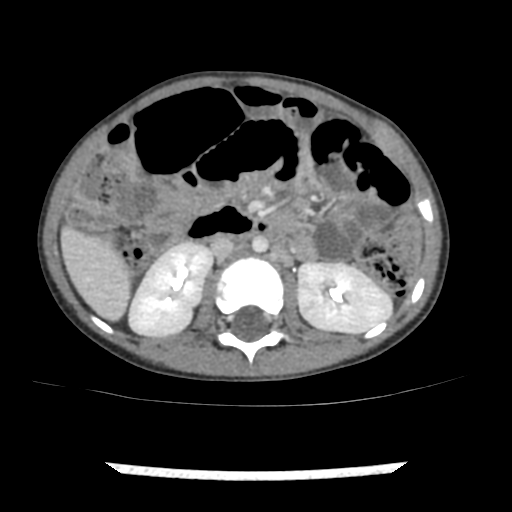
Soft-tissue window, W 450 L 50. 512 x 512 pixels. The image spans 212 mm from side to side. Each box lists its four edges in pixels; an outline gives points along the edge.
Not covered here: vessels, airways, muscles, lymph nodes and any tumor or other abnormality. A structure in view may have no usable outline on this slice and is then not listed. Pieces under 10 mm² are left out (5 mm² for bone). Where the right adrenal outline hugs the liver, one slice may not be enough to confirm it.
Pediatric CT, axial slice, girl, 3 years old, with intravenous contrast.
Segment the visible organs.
The spinal canal is at outline (245, 305) (252, 305) (259, 308) (269, 322) (268, 330) (259, 339) (251, 342) (239, 339) (231, 330) (231, 323) (234, 314) (238, 309). Liver: outline (63, 225) (102, 241) (123, 264) (129, 279) (129, 296) (120, 319) (113, 320) (101, 316) (75, 287) (62, 255). Duodenum at outline (221, 203) (229, 203) (245, 212) (262, 218) (268, 221) (272, 225) (272, 228) (267, 232) (253, 235) (243, 240) (230, 239) (225, 236) (219, 236) (211, 241) (185, 239) (183, 237) (184, 228) (195, 215). Small intestine at outline (276, 116) (306, 132) (330, 116) (344, 116) (355, 123) (393, 159) (411, 183) (412, 209) (401, 211) (386, 224) (365, 234) (348, 261) (298, 261) (282, 242) (271, 240) (269, 235) (274, 223) (266, 217) (290, 202) (292, 196) (266, 182) (245, 208) (223, 200) (196, 211) (183, 225) (180, 240) (152, 257) (139, 235) (161, 205) (162, 193) (156, 176) (173, 176) (186, 170) (248, 118). Large intestine: outline (233, 83) (254, 83) (306, 97) (318, 104) (324, 114) (315, 125) (302, 129) (279, 114) (251, 116) (246, 112) (234, 130) (184, 168) (170, 174) (153, 173) (159, 189) (159, 202) (137, 233) (137, 239) (149, 259) (143, 271) (133, 277) (107, 241) (66, 221) (64, 212) (74, 180) (104, 135) (118, 121) (125, 119) (131, 127) (132, 115) (138, 110) (193, 88) (220, 86) (235, 94) (230, 85); outline (408, 212) (415, 213) (421, 220) (422, 253) (413, 283) (404, 296) (397, 298) (356, 262) (355, 255) (362, 241) (369, 234). The right kidney is at outline (183, 242) (203, 244) (213, 254) (213, 263) (203, 283) (201, 300) (193, 308) (193, 318) (179, 333) (160, 337) (139, 335) (128, 325) (134, 293) (152, 263) (163, 252). The left kidney is at outline (310, 262) (346, 263) (362, 271) (391, 298) (390, 316) (354, 334) (311, 325) (303, 318) (298, 306) (298, 267). Bones at left=92, top=317, right=111, bottom=332; outline (247, 258) (256, 258) (266, 262) (276, 272) (281, 282) (283, 300) (277, 314) (267, 313) (254, 304) (245, 304) (231, 313) (224, 313) (217, 305) (216, 298) (222, 295) (218, 290) (222, 273) (234, 262); outline (272, 331) (279, 332) (283, 334) (283, 336) (274, 345) (266, 345) (259, 348) (255, 352) (251, 361) (242, 350) (232, 345) (225, 345) (218, 338) (220, 334) (229, 332) (243, 342) (252, 343) (259, 340); left=365, top=322, right=386, bottom=337; left=411, top=279, right=424, bottom=302; left=418, top=199, right=432, bottom=221. The skin surface is at outline (212, 72) (269, 73) (329, 88) (387, 118) (419, 153) (445, 209) (449, 234) (448, 260) (441, 289) (427, 315) (387, 350) (353, 365) (288, 380) (226, 382) (179, 378) (141, 368) (106, 350) (75, 326) (56, 302) (40, 264) (37, 235) (46, 192) (64, 158) (90, 130) (145, 94) (179, 78).